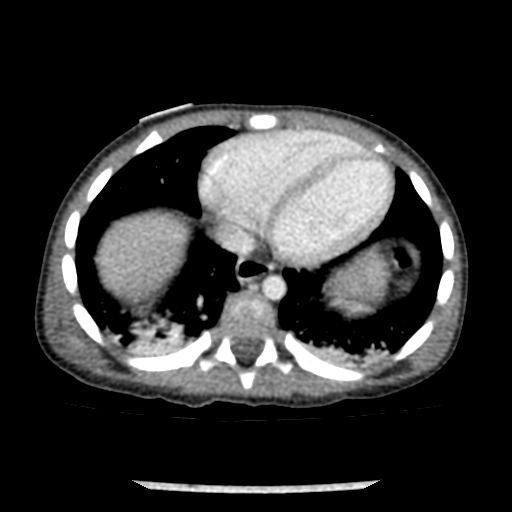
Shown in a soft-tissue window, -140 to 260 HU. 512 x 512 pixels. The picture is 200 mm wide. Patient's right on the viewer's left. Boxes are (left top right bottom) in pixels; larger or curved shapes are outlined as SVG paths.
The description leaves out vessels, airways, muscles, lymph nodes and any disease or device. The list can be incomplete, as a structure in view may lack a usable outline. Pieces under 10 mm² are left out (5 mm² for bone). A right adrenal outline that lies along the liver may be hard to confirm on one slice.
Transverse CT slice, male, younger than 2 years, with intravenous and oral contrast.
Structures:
The spinal canal is at (233 336 260 360). Right lung at outline M199 125H222L233 131L202 161L197 179L199 214L196 221L210 239L245 263L247 272L240 280L239 289L227 300L213 327L197 336L186 334L180 323L152 305L182 261L191 232L189 221L161 210L136 214L111 226L101 241L96 261L104 285L133 306L137 317L125 332L103 327L84 306L78 288L75 245L80 221L91 202L125 163L176 132Z. Left lung at outline M401 183L409 184L429 211L439 237L440 256L437 263L439 278L429 312L401 344L394 345L389 338L392 327L387 312L390 307L414 291L423 266L422 251L412 240L403 236L376 235L386 219L396 187Z. Heart: outline M290 128L319 129L345 136L376 153L387 164L393 179L389 205L363 240L332 257L305 266L277 261L231 239L208 216L198 183L206 156L218 144L244 134Z. Esophagus at (235 257 272 281). Liver: outline M151 210L182 214L189 222V242L183 261L171 279L150 298L128 303L103 283L96 263L97 251L111 224Z. The spleen is at (329 298 374 315). Stomach: (334 248 388 301). The large intestine is at (390 243 414 272). Bones at (62 254 76 292); (65 211 79 247); (73 304 101 342); (87 168 111 201); outline M205 332H208L210 335V344L189 366L164 371H148L134 367L128 361L131 358L163 356L179 352L184 348H191L200 341L201 337Z; (136 131 161 153); (215 337 235 365); (240 372 254 388); (250 115 275 128); outline M267 338L272 341L276 352L275 363L280 365L289 364L291 366L286 373L273 362H267L263 365H256V361L264 349Z; outline M288 334H290L297 342L303 345L310 353L320 359L324 361L328 360L334 365L358 372L362 375L361 377L355 380H334L320 376L304 369L298 363L295 356L286 347L285 338Z; (396 322 432 359); (410 171 431 204); (438 270 453 303); (440 222 453 258). Skin surface: outline M224 103L308 105L359 116L398 136L433 172L456 214L467 258V296L461 330L451 355L435 373L416 385L384 397L314 409L239 405L183 407L92 387L63 371L46 355L35 328L40 268L54 218L76 178L102 149L142 119L178 106Z.